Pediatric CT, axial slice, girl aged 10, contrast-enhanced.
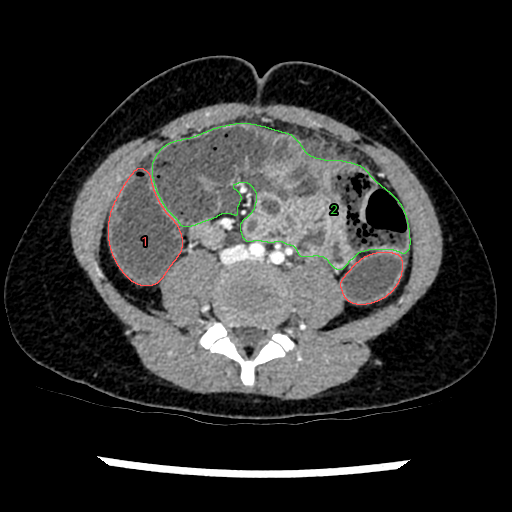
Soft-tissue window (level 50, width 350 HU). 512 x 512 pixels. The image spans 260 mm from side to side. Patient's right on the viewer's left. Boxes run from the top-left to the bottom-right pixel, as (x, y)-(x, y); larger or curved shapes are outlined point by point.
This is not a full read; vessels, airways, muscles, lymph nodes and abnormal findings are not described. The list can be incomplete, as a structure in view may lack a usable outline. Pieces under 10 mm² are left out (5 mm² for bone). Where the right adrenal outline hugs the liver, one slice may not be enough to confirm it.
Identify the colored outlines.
1: large intestine
2: small intestine
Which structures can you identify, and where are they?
- Small intestine: outline (235, 123) (256, 124) (291, 134) (311, 156) (342, 160) (363, 167) (401, 204) (409, 228) (409, 249) (405, 253) (392, 249) (361, 251) (342, 269) (336, 269) (322, 256) (300, 256) (292, 245) (281, 241) (246, 241) (242, 237) (240, 223) (252, 211) (256, 201) (255, 191) (246, 182) (233, 185) (241, 196) (236, 215) (222, 213) (195, 225) (180, 225) (156, 191) (152, 177) (152, 162) (156, 154) (170, 142)
- Large intestine: outline (137, 168) (149, 173) (159, 202) (177, 224) (182, 237) (180, 253) (163, 277) (152, 285) (137, 284) (122, 272) (112, 255) (108, 240) (108, 221) (114, 201); outline (376, 252) (392, 252) (401, 257) (402, 271) (398, 283) (390, 293) (377, 301) (366, 304) (356, 304) (348, 301) (340, 287) (342, 278) (361, 258)
- Skeleton: outline (215, 323) (219, 323) (224, 327) (227, 332) (226, 336) (244, 361) (253, 361) (262, 348) (271, 340) (274, 334) (285, 335) (293, 343) (293, 347) (286, 351) (282, 357) (273, 358) (257, 364) (253, 370) (253, 383) (251, 385) (246, 385) (241, 379) (241, 365) (236, 360) (222, 353) (211, 352) (200, 343) (203, 335)
- Outer skin contour: outline (206, 56) (232, 56) (264, 68) (298, 61) (335, 70) (375, 96) (440, 172) (463, 206) (481, 242) (496, 295) (496, 319) (491, 341) (480, 361) (458, 382) (433, 395) (378, 409) (285, 419) (223, 419) (120, 401) (57, 375) (34, 361) (21, 348) (2, 301) (1, 285) (14, 250) (47, 191) (97, 127) (135, 89) (169, 68)